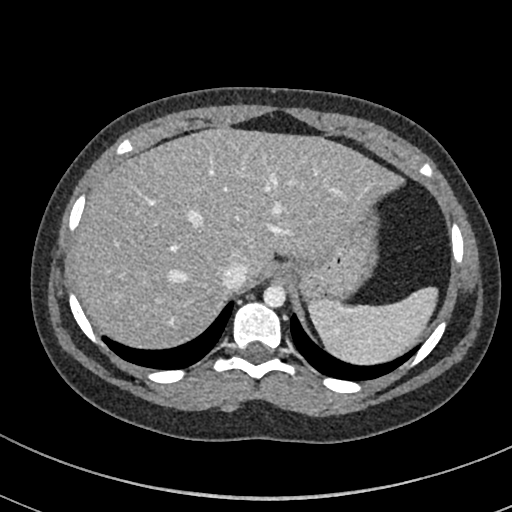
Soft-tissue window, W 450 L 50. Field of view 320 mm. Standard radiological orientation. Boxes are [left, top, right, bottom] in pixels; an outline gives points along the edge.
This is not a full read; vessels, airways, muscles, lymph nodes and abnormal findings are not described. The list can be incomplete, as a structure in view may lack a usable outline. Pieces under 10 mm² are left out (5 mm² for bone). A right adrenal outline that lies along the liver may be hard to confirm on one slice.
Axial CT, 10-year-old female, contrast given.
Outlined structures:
| Organ or tissue | Where |
|---|---|
| Spinal canal | [244, 340, 268, 364] |
| Right lung | outline 229,304 231,304 231,311 221,334 213,346 201,358 184,367 162,369 133,363 121,357 107,343 107,340 110,340 136,350 170,350 177,348 195,340 203,334 |
| Left lung | outline 293,317 297,319 305,335 318,348 340,362 352,366 381,366 393,362 405,355 406,358 394,369 370,379 343,379 341,377 327,375 319,371 296,346 290,330 290,322 |
| Esophagus | [275, 259, 296, 276] |
| Liver | outline 216,128 327,138 367,156 406,180 369,207 320,257 301,261 275,254 253,282 231,293 208,323 187,341 159,349 136,348 120,343 99,331 91,322 68,270 70,246 90,193 104,176 129,158 169,140 |
| Spleen | outline 426,286 435,286 439,291 427,326 403,352 377,364 350,363 330,353 308,309 310,302 322,299 349,305 392,304 |
| Stomach | outline 370,209 375,212 378,222 378,259 370,278 345,299 320,297 304,302 294,280 298,265 314,262 331,252 |
| Bones | [69, 196, 84, 229]; outline 71,295 75,297 86,319 89,322 92,333 95,338 94,341 83,331 76,321 70,306; [117, 140, 132, 153]; [149, 370, 183, 383]; outline 233,357 241,358 255,366 273,359 277,359 281,363 291,366 294,369 294,371 292,374 286,371 274,369 267,371 258,378 252,377 247,372 239,368 233,367 221,371 215,369 214,365 218,360 229,360; [234, 303, 280, 348]; [323, 378, 359, 393]; outline 442,323 444,324 443,332 436,344 422,359 412,364 421,347 435,329; [420, 164, 431, 175]; [452, 225, 463, 261] |
| Skin surface | outline 228,86 319,90 379,104 427,131 463,175 485,214 495,241 501,276 499,311 489,345 473,373 449,399 430,413 377,435 339,443 181,439 132,425 102,411 78,394 52,364 34,322 30,271 42,216 62,176 87,144 123,114 167,96 |